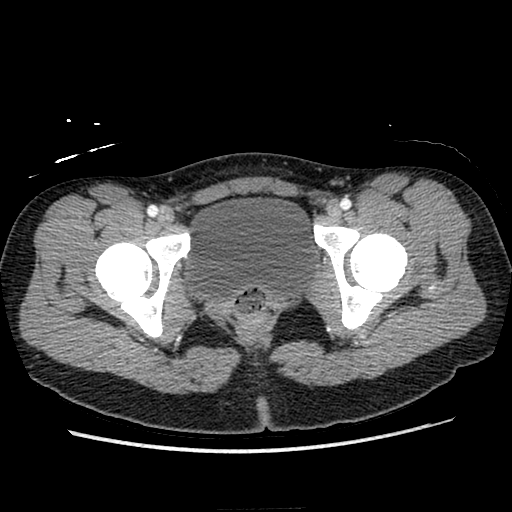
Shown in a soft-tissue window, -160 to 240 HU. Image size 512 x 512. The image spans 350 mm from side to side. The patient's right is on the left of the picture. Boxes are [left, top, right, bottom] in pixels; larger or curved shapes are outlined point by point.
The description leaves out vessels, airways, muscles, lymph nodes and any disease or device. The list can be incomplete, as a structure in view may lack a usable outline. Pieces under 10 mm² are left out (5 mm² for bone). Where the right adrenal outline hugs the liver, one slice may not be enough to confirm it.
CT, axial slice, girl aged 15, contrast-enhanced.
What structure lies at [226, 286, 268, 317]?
Uterus and cervix.
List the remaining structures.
- Right femoral head: outline 119,244 131,244 140,248 147,255 151,268 151,277 146,289 137,297 127,300 111,297 102,286 96,273 96,263 101,254 111,246
- Urinary bladder: outline 250,198 282,200 304,213 317,250 317,268 311,283 302,291 285,297 275,296 256,284 245,285 224,300 196,297 187,284 194,219 216,204
- Rectum: [238, 313, 269, 338]
- Left femoral head: outline 375,234 384,234 395,239 405,251 407,257 405,267 397,282 390,288 382,291 369,289 361,285 356,280 351,265 351,256 356,245 363,239
- Other bones: outline 180,233 189,235 189,250 184,257 181,257 174,264 162,303 162,332 157,337 153,337 148,335 121,308 121,303 141,295 149,298 158,288 158,265 146,253 145,244 153,238; outline 316,224 351,228 355,229 360,235 359,241 349,248 343,256 344,277 352,287 359,284 366,289 379,292 382,297 370,310 371,312 366,320 356,328 347,328 341,321 342,302 339,287 329,254 315,241 314,226
- Outer skin contour: outline 242,152 282,154 345,168 421,166 447,172 470,186 489,210 511,262 510,296 490,353 478,363 459,371 423,399 370,421 324,429 233,437 151,429 74,405 39,385 20,354 1,295 1,247 25,206 44,190 69,180 94,176 152,176 208,158